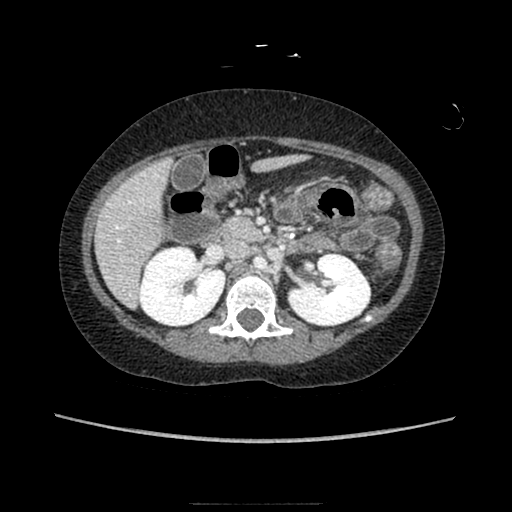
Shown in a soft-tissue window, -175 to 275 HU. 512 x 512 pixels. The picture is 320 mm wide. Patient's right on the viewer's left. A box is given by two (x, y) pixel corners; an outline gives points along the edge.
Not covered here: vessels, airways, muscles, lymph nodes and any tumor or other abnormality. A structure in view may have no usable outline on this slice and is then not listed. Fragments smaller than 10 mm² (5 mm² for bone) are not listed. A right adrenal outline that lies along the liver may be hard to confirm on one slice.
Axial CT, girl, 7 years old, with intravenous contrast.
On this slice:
- Spinal canal: (238, 310)-(261, 330)
- Liver: outline (167, 157) (172, 158) (172, 162) (161, 196) (162, 238) (141, 265) (136, 305) (129, 308) (112, 293) (98, 266) (94, 249) (98, 216) (104, 203) (124, 182) (146, 166); outline (296, 154) (306, 155) (308, 156) (308, 158) (289, 165) (263, 172) (253, 171) (250, 167) (251, 163) (257, 160)
- Gallbladder: (172, 154)-(205, 190)
- Pancreas: (224, 217)-(265, 241)
- Duodenum: (210, 227)-(230, 245)
- Small intestine: outline (325, 182) (351, 188) (371, 214) (382, 214) (396, 220) (399, 224) (398, 234) (391, 238) (378, 238) (362, 252) (333, 249) (290, 253) (287, 245) (291, 239) (317, 231) (330, 235) (334, 228) (313, 219) (283, 223) (276, 220) (273, 209) (283, 199)
- Large intestine: outline (223, 143) (233, 144) (239, 152) (244, 173) (243, 184) (225, 193) (213, 203) (218, 221) (205, 239) (190, 244) (169, 241) (164, 233) (169, 197) (174, 193) (200, 190) (206, 180) (207, 152) (211, 147); (360, 181)-(395, 211); (375, 240)-(401, 271)
- Right kidney: outline (175, 247) (189, 248) (202, 266) (218, 269) (225, 277) (221, 294) (213, 306) (202, 317) (186, 325) (162, 323) (147, 314) (140, 303) (140, 288) (148, 262) (162, 250)
- Left kidney: outline (326, 254) (339, 254) (348, 258) (365, 278) (370, 296) (367, 305) (354, 317) (334, 325) (317, 325) (305, 321) (294, 311) (289, 303) (288, 294) (293, 288) (320, 286) (323, 274) (317, 267) (317, 261)
- Bones: outline (248, 275) (261, 279) (271, 288) (275, 298) (273, 312) (275, 322) (283, 328) (291, 328) (291, 333) (255, 338) (250, 336) (247, 338) (242, 336) (231, 337) (210, 333) (210, 327) (220, 326) (227, 317) (226, 298) (228, 292) (238, 280) with a hole (246, 306) (256, 307) (265, 318) (262, 324) (251, 333) (247, 332) (235, 318)
- Skin surface: outline (224, 88) (287, 90) (322, 98) (356, 112) (383, 132) (411, 161) (435, 198) (443, 223) (445, 246) (433, 305) (405, 348) (382, 369) (365, 379) (346, 385) (285, 389) (260, 381) (194, 387) (138, 377) (116, 368) (101, 357) (81, 334) (68, 311) (58, 264) (60, 232) (68, 203) (85, 174) (120, 134) (148, 112) (190, 94)